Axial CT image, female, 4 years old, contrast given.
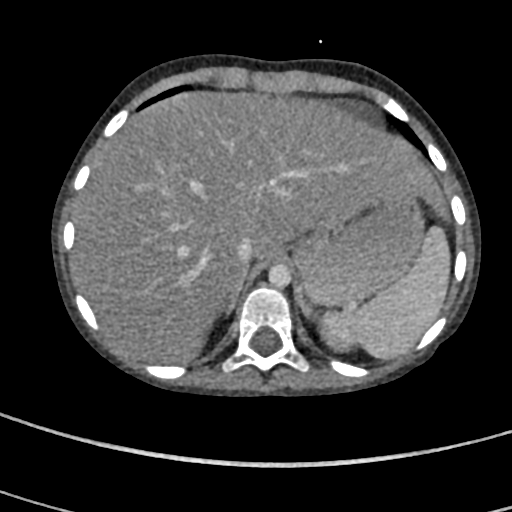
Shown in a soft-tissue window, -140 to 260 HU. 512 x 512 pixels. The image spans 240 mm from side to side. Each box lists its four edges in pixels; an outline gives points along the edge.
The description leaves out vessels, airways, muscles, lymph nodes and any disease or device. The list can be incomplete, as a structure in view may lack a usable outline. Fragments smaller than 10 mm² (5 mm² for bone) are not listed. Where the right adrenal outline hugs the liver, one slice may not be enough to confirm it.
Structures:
Liver: outline (199, 91) (247, 92) (323, 104) (402, 139) (419, 156) (439, 186) (449, 209) (449, 221) (444, 221) (418, 194) (393, 197) (360, 207) (311, 239) (272, 255) (244, 261) (202, 347) (191, 359) (161, 363) (130, 355) (102, 327) (80, 285) (74, 259) (78, 209) (96, 162) (130, 119) (160, 100)
Right adrenal gland: outline (246, 264) (248, 265) (248, 268) (238, 292) (234, 306) (232, 310) (228, 314) (226, 314) (225, 310) (236, 289) (242, 273) (243, 266)
Spinal canal: outline (267, 326) (278, 333) (281, 338) (282, 347) (270, 355) (264, 356) (251, 348) (249, 342) (253, 334) (258, 329)
Stomach: outline (403, 197) (411, 197) (423, 217) (421, 242) (410, 266) (371, 297) (337, 305) (314, 302) (305, 289) (294, 250) (323, 235) (358, 210)
Left adrenal gland: left=297, top=284, right=311, bottom=319
Left kidney: outline (318, 317) (321, 317) (326, 324) (335, 328) (347, 338) (355, 342) (357, 344) (357, 349) (355, 351) (347, 353) (339, 353) (330, 349) (323, 341) (320, 335) (317, 322)
Spleen: outline (433, 226) (441, 229) (447, 242) (448, 284) (435, 319) (409, 349) (392, 359) (382, 359) (324, 320) (326, 310) (356, 310) (400, 279) (413, 265) (426, 234)
Left lung: outline (398, 123) (401, 123) (406, 126) (414, 134) (419, 142) (419, 145) (417, 145) (406, 136) (398, 126)
Bones: left=63, top=222, right=73, bottom=248; left=74, top=166, right=89, bottom=189; left=76, top=296, right=97, bottom=328; left=105, top=111, right=126, bottom=135; left=147, top=366, right=183, bottom=378; outline (261, 288) (274, 290) (285, 300) (290, 320) (289, 337) (295, 351) (302, 357) (307, 366) (304, 371) (284, 361) (279, 361) (267, 369) (262, 369) (253, 363) (244, 363) (230, 371) (223, 369) (223, 364) (232, 354) (236, 353) (239, 346) (240, 321) (244, 305) (250, 294) with a hole (259, 325) (273, 327) (283, 342) (283, 347) (280, 350) (266, 358) (258, 355) (247, 345) (252, 333); left=332, top=361, right=366, bottom=376; left=384, top=99, right=407, bottom=120; left=418, top=318, right=445, bottom=348; left=428, top=145, right=446, bottom=170; left=451, top=196, right=465, bottom=224; left=455, top=252, right=466, bottom=280
Skin surface: outline (201, 54) (230, 54) (266, 60) (323, 58) (361, 64) (399, 85) (441, 130) (465, 172) (475, 200) (481, 255) (477, 284) (465, 316) (423, 363) (387, 383) (339, 395) (306, 398) (201, 396) (167, 391) (131, 376) (100, 355) (80, 334) (62, 300) (52, 257) (52, 216) (64, 178) (95, 123) (128, 84) (159, 64)